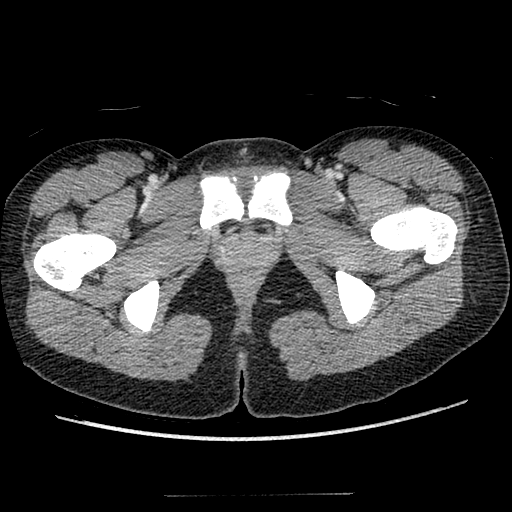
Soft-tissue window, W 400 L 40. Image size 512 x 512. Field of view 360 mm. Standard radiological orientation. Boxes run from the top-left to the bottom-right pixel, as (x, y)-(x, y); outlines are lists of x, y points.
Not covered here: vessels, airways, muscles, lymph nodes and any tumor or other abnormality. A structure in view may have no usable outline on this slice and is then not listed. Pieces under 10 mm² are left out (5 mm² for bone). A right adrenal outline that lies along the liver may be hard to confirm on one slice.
Transverse CT slice, female, 16 years old, IV and oral contrast given.
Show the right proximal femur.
Outline (74, 235) (96, 235) (107, 238) (115, 244) (115, 251) (107, 260) (82, 275) (78, 287) (62, 290) (48, 283) (37, 273) (34, 259) (42, 246) (60, 238); 15.2 cm².
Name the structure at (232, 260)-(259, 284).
Rectum.
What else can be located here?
Left proximal femur: outline (416, 208) (427, 208) (445, 214) (455, 225) (452, 251) (440, 263) (428, 263) (425, 260) (426, 246) (423, 243) (408, 249) (389, 248) (376, 243) (370, 235) (373, 226) (378, 221); 15.7 cm²
Other bones: (124, 281)-(159, 331); (200, 176)-(244, 228); (248, 173)-(291, 225); (336, 271)-(374, 323)
Skin surface: outline (363, 126) (414, 128) (433, 134) (460, 150) (487, 184) (510, 256) (510, 295) (496, 322) (478, 341) (429, 377) (380, 401) (326, 415) (267, 419) (238, 407) (220, 417) (194, 420) (143, 415) (91, 401) (46, 381) (25, 363) (1, 295) (1, 216) (15, 185) (42, 159) (71, 144) (104, 138) (136, 140) (177, 156) (210, 142) (232, 138) (273, 138) (307, 148) (344, 130)